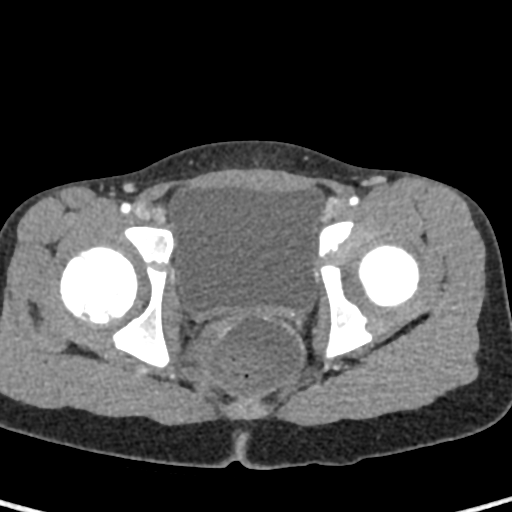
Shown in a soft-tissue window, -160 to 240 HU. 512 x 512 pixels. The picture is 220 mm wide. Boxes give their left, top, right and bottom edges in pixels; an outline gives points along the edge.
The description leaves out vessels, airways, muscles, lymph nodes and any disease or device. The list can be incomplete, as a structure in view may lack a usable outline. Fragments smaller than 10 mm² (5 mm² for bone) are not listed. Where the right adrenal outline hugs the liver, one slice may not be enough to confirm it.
Axial CT, male, 6 years old, with contrast.
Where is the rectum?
Outline (244, 311) (285, 322) (299, 334) (304, 349) (303, 363) (294, 377) (273, 391) (252, 399) (238, 397) (217, 385) (203, 370) (196, 354) (198, 339) (209, 324).
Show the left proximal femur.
Outline (381, 247) (399, 248) (406, 252) (415, 264) (415, 288) (407, 298) (397, 303) (379, 304) (375, 302) (368, 294) (360, 276) (360, 265) (364, 257) (370, 251).
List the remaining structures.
- Urinary bladder: outline (212, 184) (246, 184) (266, 188) (312, 186) (323, 193) (324, 202) (315, 234) (317, 294) (309, 309) (298, 312) (242, 307) (202, 315) (187, 309) (178, 285) (169, 203) (180, 188)
- Right proximal femur: outline (93, 248) (108, 248) (117, 252) (130, 264) (134, 275) (135, 292) (131, 304) (122, 315) (111, 315) (104, 322) (87, 320) (76, 315) (65, 305) (61, 294) (61, 280) (68, 263) (82, 251)
- Other bones: outline (148, 267) (165, 272) (161, 297) (161, 327) (168, 361) (161, 367) (119, 349) (116, 347) (113, 339) (116, 332) (139, 317) (149, 305) (152, 285) (147, 272); outline (142, 226) (165, 229) (171, 233) (173, 246) (167, 262) (163, 261) (158, 263) (155, 260) (152, 260) (150, 262) (145, 261) (138, 249) (126, 236) (125, 231) (128, 228); outline (345, 221) (350, 221) (353, 224) (348, 236) (337, 245) (336, 250) (334, 251) (330, 249) (321, 256) (319, 253) (319, 248) (320, 234) (322, 231) (330, 225); outline (327, 265) (332, 265) (339, 269) (343, 296) (366, 319) (364, 328) (371, 335) (371, 339) (368, 342) (331, 357) (328, 357) (326, 354) (330, 340) (331, 312) (321, 272) (322, 267)
- Outer skin contour: outline (236, 140) (295, 144) (359, 166) (425, 176) (468, 196) (491, 225) (510, 281) (507, 285) (511, 308) (510, 414) (474, 435) (439, 445) (348, 465) (279, 470) (242, 467) (200, 469) (144, 463) (1, 430) (1, 220) (27, 199) (49, 188) (126, 173) (191, 147)